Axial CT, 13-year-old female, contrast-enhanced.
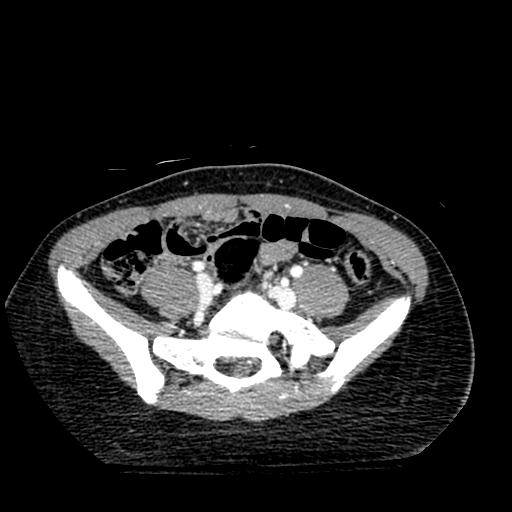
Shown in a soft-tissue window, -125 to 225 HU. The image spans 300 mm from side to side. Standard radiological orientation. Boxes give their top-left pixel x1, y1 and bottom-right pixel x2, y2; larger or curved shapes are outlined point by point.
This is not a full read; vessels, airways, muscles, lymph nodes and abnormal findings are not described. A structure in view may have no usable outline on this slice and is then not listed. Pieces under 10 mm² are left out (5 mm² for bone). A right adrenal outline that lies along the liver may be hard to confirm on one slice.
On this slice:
The small intestine is at outline [238, 206, 336, 222, 345, 228, 346, 238, 331, 257, 316, 261, 297, 251, 290, 259, 273, 261, 256, 273, 261, 241, 257, 237, 242, 235, 227, 237, 212, 252, 215, 280, 201, 257, 191, 257, 183, 265, 165, 264, 164, 231, 174, 218, 181, 220, 189, 242, 198, 247, 209, 234, 229, 228, 245, 217, 242, 209, 238, 210, 232, 222, 207, 220, 201, 216, 211, 210]. The large intestine is at outline [152, 219, 161, 225, 165, 261, 146, 273, 134, 296, 126, 297, 120, 294, 102, 273, 99, 263, 100, 256, 104, 247, 111, 240]; x1=213 y1=236 x2=260 y2=290; x1=344 y1=242 x2=371 y2=287. Bones: outline [61, 266, 69, 270, 81, 282, 95, 302, 108, 315, 147, 340, 150, 359, 163, 376, 163, 384, 155, 394, 156, 400, 154, 402, 147, 402, 138, 393, 135, 374, 115, 340, 62, 295, 57, 281, 58, 269]; outline [247, 292, 259, 296, 277, 310, 310, 320, 333, 342, 333, 350, 322, 355, 311, 353, 301, 366, 292, 367, 293, 345, 275, 329, 269, 334, 265, 346, 279, 364, 281, 373, 234, 392, 203, 374, 176, 367, 153, 351, 154, 340, 158, 336, 206, 339, 214, 316, 234, 297] with a hole [221, 355, 258, 357, 262, 366, 250, 377, 225, 376, 213, 367, 214, 360]; outline [401, 298, 409, 299, 407, 313, 402, 322, 349, 371, 343, 377, 343, 383, 335, 391, 332, 391, 331, 387, 335, 383, 332, 380, 333, 377, 322, 377, 319, 374, 327, 369, 335, 357, 340, 344, 363, 330, 391, 304]. Skin surface at outline [252, 163, 280, 163, 306, 168, 372, 198, 416, 224, 432, 240, 452, 270, 473, 333, 471, 390, 447, 426, 426, 447, 396, 467, 285, 474, 123, 473, 97, 457, 66, 428, 26, 369, 10, 328, 6, 297, 36, 247, 60, 221, 87, 206, 173, 172, 197, 166].